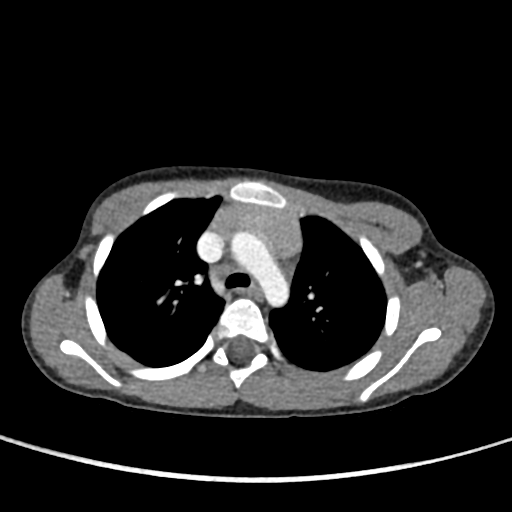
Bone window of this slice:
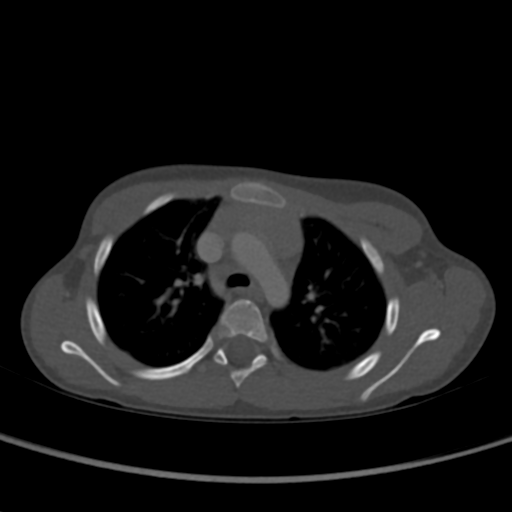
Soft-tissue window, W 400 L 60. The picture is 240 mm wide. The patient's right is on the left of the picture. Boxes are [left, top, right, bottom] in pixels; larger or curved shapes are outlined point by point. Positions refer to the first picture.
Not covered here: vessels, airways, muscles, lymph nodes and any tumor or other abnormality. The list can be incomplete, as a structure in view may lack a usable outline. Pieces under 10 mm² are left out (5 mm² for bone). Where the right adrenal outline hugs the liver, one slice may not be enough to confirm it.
Transverse CT slice, female aged 4, with contrast.
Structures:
| Structure | Location |
|---|---|
| Right lung | outline 212,199 217,199 218,203 193,243 193,256 205,268 184,279 175,278 171,286 153,301 155,313 152,317 160,312 165,302 171,307 167,315 170,318 176,312 181,300 179,297 170,299 175,289 183,296 185,287 200,288 206,282 211,293 223,303 217,319 203,342 184,359 169,365 143,363 119,347 108,334 98,304 100,273 116,241 138,221 174,200 195,202 with a hole 184,228 186,231 177,254 175,241 |
| Thymus | outline 228,204 274,208 293,215 300,229 300,248 291,256 285,259 280,258 270,250 259,236 247,229 235,231 226,240 210,226 210,223 217,211 |
| Spinal canal | [230, 340, 251, 361] |
| Esophagus | [234, 282, 263, 301] |
| Left lung | outline 307,218 328,222 361,251 385,297 385,315 375,340 354,359 328,369 311,369 294,362 282,350 270,323 271,314 290,303 294,276 304,251 303,222 with a hole 310,283 318,296 313,302 303,304 301,301 with a hole 317,305 323,305 324,309 313,323 309,318 |
| Skeleton | outline 64,340 70,340 75,342 110,377 116,380 119,383 119,385 116,386 110,383 83,358 77,355 67,354 63,352 60,348 60,344; outline 87,298 90,298 95,303 103,324 105,333 103,344 98,342 89,325 85,305; [93, 236, 112, 274]; outline 209,336 211,336 213,342 212,347 185,373 162,380 149,380 138,377 132,372 134,370 148,368 165,368 178,364 196,353 205,344; [144, 193, 174, 213]; [214, 348, 227, 365]; [220, 299, 267, 341]; [230, 182, 285, 207]; [230, 354, 266, 386]; outline 376,351 379,351 381,353 380,357 376,364 367,373 355,379 345,378 349,371 358,362; [360, 238, 384, 273]; outline 434,327 440,331 440,335 437,339 426,341 420,344 410,354 401,367 394,374 375,388 365,400 362,400 360,398 362,393 368,387 387,374 399,363 415,343 418,336 425,329; [385, 297, 399, 335] |
| Outer skin contour | outline 172,165 235,166 352,180 382,186 400,194 420,211 446,246 474,264 487,280 493,297 493,316 482,344 468,364 441,387 383,411 338,419 232,421 153,415 61,388 39,369 26,347 22,334 22,313 26,301 36,284 70,250 89,208 102,191 135,172 |